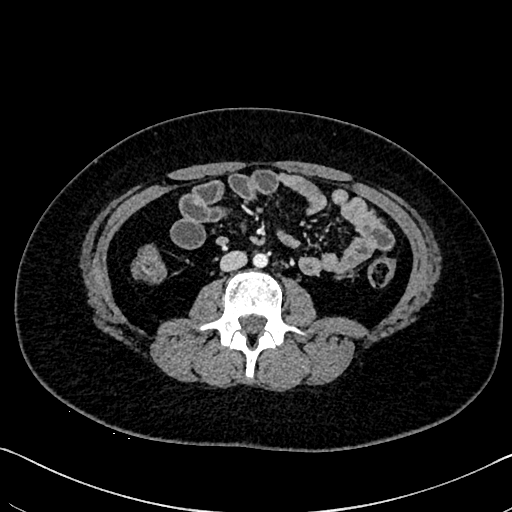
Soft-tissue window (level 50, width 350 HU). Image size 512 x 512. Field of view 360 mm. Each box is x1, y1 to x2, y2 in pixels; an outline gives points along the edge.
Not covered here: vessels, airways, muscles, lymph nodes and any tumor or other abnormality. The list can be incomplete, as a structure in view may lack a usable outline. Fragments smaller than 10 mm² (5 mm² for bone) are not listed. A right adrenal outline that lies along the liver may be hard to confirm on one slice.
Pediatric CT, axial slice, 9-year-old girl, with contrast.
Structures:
Large intestine: x1=131 y1=244 x2=166 y2=283; x1=367 y1=257 x2=396 y2=288
Small intestine: outline [215, 179, 221, 180, 224, 185, 223, 195, 215, 205, 217, 207, 225, 207, 227, 210, 226, 214, 217, 221, 202, 222, 205, 230, 205, 240, 201, 246, 196, 249, 180, 247, 170, 235, 172, 225, 183, 217, 179, 206, 180, 199, 194, 187]; outline [257, 169, 267, 169, 274, 173, 297, 175, 310, 180, 322, 190, 326, 201, 325, 207, 320, 211, 308, 214, 306, 208, 309, 200, 297, 189, 289, 187, 282, 182, 277, 184, 277, 188, 272, 193, 257, 193, 252, 200, 244, 199, 230, 187, 228, 175, 239, 173, 248, 177]; outline [279, 230, 282, 230, 290, 236, 297, 239, 300, 242, 299, 246, 288, 247, 284, 245, 277, 235]; outline [337, 189, 344, 189, 350, 197, 361, 197, 373, 208, 388, 224, 394, 238, 394, 245, 388, 251, 375, 249, 368, 259, 348, 273, 339, 274, 324, 269, 316, 276, 308, 275, 300, 268, 300, 258, 310, 256, 317, 259, 326, 253, 331, 253, 340, 259, 343, 257, 343, 251, 359, 237, 356, 225, 342, 214, 342, 209, 338, 205, 331, 201, 331, 194]
Bones: outline [249, 272, 267, 275, 276, 282, 281, 291, 281, 320, 300, 332, 288, 329, 283, 333, 283, 339, 279, 344, 273, 348, 262, 349, 255, 359, 251, 377, 246, 375, 246, 354, 243, 351, 223, 345, 217, 328, 201, 329, 202, 326, 222, 316, 226, 288, 230, 280, 238, 274] with a hole [250, 313, 261, 314, 267, 318, 264, 328, 266, 331, 253, 351, 246, 347, 245, 338, 237, 331, 240, 328, 237, 319, 241, 315]
Skin surface: outline [220, 108, 275, 108, 305, 112, 371, 130, 419, 159, 470, 209, 485, 231, 499, 263, 503, 284, 503, 325, 493, 373, 466, 407, 428, 429, 374, 445, 336, 451, 277, 451, 170, 443, 123, 433, 69, 407, 38, 381, 18, 342, 14, 294, 22, 254, 41, 216, 85, 166, 116, 143, 159, 122]